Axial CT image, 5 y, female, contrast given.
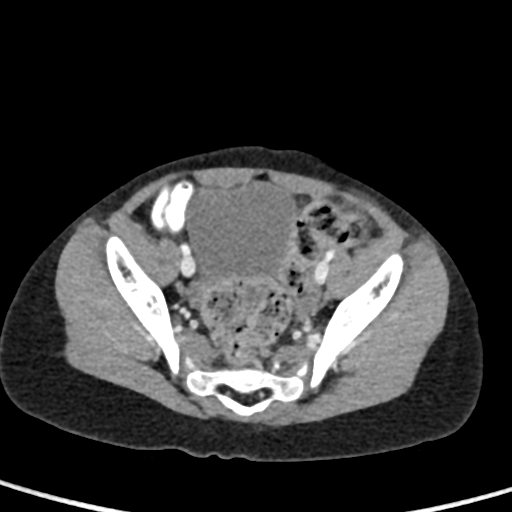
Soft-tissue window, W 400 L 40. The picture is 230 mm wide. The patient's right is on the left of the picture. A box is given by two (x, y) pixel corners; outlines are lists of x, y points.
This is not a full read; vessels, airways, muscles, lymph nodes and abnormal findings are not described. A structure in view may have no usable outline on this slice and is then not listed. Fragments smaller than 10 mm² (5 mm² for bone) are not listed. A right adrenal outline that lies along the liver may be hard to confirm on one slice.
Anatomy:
- Small intestine: outline (183, 178) (191, 180) (195, 187) (185, 209) (185, 226) (179, 233) (157, 231) (152, 227) (150, 222) (150, 213) (157, 194) (164, 184) (172, 184)
- Urinary bladder: outline (254, 181) (266, 182) (280, 190) (292, 208) (291, 234) (280, 266) (268, 275) (212, 277) (205, 274) (196, 261) (188, 232) (187, 208) (193, 196) (202, 188) (234, 190)
- Rectum: outline (247, 277) (270, 277) (281, 284) (291, 298) (292, 314) (286, 328) (271, 345) (248, 364) (235, 365) (226, 360) (210, 335) (199, 304) (202, 293) (212, 284) (222, 279)
- Large intestine: outline (318, 199) (332, 200) (348, 208) (365, 212) (372, 220) (373, 230) (368, 239) (356, 245) (325, 248) (309, 270) (304, 291) (294, 296) (280, 281) (278, 273) (288, 253) (296, 212)
- Skeleton: outline (114, 236) (122, 242) (136, 264) (163, 295) (173, 338) (178, 347) (176, 373) (172, 370) (162, 348) (124, 299) (111, 276) (106, 247) (109, 239); outline (197, 370) (206, 373) (254, 370) (279, 378) (295, 376) (301, 380) (303, 385) (301, 392) (294, 399) (283, 401) (274, 398) (261, 411) (242, 415) (227, 407) (217, 395) (225, 396) (242, 406) (251, 407) (272, 398) (275, 394) (274, 389) (270, 386) (262, 386) (248, 391) (241, 391) (224, 382) (219, 382) (213, 386) (213, 393) (199, 395) (192, 391) (187, 384) (188, 375); outline (394, 254) (400, 257) (402, 269) (391, 297) (352, 340) (353, 344) (337, 354) (319, 382) (312, 386) (314, 358) (337, 307)
- Outer skin contour: outline (238, 145) (295, 149) (331, 163) (402, 206) (447, 251) (473, 297) (483, 347) (480, 392) (473, 410) (459, 428) (433, 441) (374, 455) (321, 461) (260, 462) (129, 449) (94, 441) (29, 415) (1, 392) (1, 315) (42, 250) (86, 209) (138, 174) (177, 158)